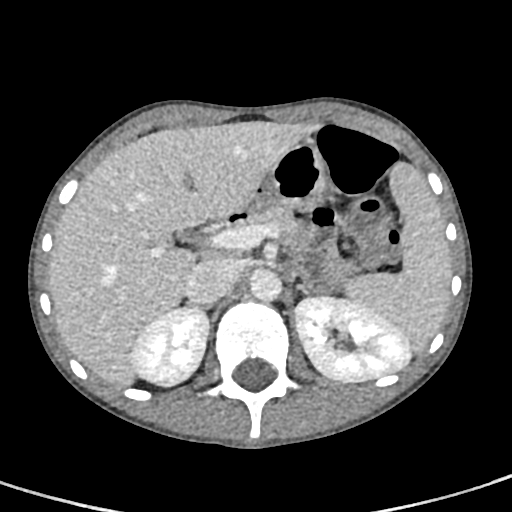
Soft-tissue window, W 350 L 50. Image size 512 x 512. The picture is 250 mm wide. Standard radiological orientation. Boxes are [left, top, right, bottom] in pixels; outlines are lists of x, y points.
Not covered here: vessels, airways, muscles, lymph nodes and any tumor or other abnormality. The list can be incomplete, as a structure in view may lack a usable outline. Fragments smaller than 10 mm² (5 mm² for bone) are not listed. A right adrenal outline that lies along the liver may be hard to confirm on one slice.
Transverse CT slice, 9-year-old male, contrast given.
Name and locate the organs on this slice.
Spinal canal: [235, 359, 274, 391]
Liver: outline 236,123 319,124 320,127 276,158 253,194 239,209 220,219 180,227 166,238 161,246 163,249 185,251 196,257 187,273 181,297 175,306 150,319 139,331 129,357 134,376 132,381 122,385 103,379 72,354 56,326 48,276 50,254 60,219 85,178 131,142 161,131
Spleen: outline 400,161 421,172 435,198 450,265 450,297 446,315 430,342 419,352 413,350 408,337 395,324 352,299 344,290 345,284 357,276 397,274 403,269 404,220 390,184 392,169
Stomach: outline 299,144 314,148 325,170 328,189 322,202 304,209 274,204 249,214 240,223 227,226 224,223 225,220 250,201 278,158
Pancreas: outline 273,206 279,206 284,208 293,216 296,223 294,229 290,231 282,231 280,225 275,221 267,221 260,224 249,224 247,222 247,218 249,216 261,213; [337, 259, 361, 275]
Duodenum: [196, 234, 223, 260]
Small intestine: outline 324,204 337,209 335,247 341,260 336,265 335,272 345,281 339,294 315,295 303,282 286,284 280,275 277,259 281,235 291,233 298,227 294,213 312,210
Large intestine: outline 326,123 358,130 394,146 401,153 400,159 383,175 374,190 374,194 393,213 399,230 401,258 395,264 384,263 377,269 361,267 354,260 349,242 338,230 338,222 350,201 331,189 328,171 316,142 319,130
Left adrenal gland: [297, 284, 309, 293]
Right kidney: outline 180,308 193,308 207,317 208,334 205,348 197,367 187,378 173,385 160,385 134,370 132,353 142,330 150,322
Left kidney: outline 319,296 355,302 397,328 409,344 407,365 358,382 337,381 323,375 304,350 295,319 296,308 302,300
Bones: [40, 294, 50, 314]; [42, 234, 52, 251]; [59, 180, 77, 203]; [70, 360, 86, 378]; [125, 389, 150, 400]; outline 248,302 264,305 281,318 288,343 285,375 296,385 288,386 282,396 271,397 264,403 259,434 256,437 250,435 252,420 244,401 230,398 221,390 215,395 208,393 223,383 216,351 219,324 231,308 with a hole 257,355 272,363 279,375 264,390 252,393 241,388 230,376 234,367 246,356; [376, 375, 397, 386]; [428, 173, 442, 194]; [430, 334, 443, 352]; [446, 224, 456, 240]; [451, 276, 461, 294]
Skin surface: outline 317,97 362,102 397,118 420,139 449,178 469,240 471,292 459,335 441,366 404,400 364,423 327,437 259,449 223,447 162,435 121,419 85,397 60,373 44,349 28,297 28,261 34,231 46,199 59,177 103,130 147,104 184,99 261,106